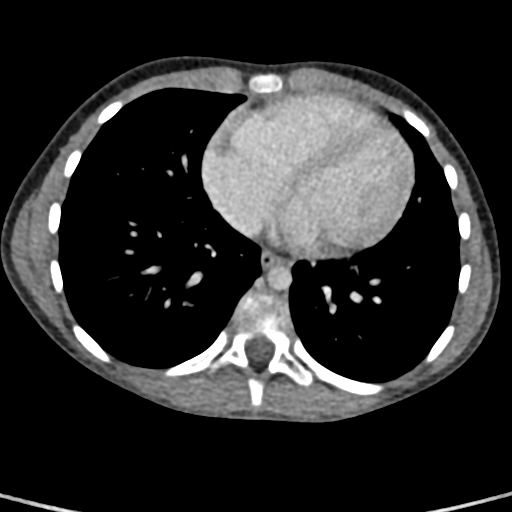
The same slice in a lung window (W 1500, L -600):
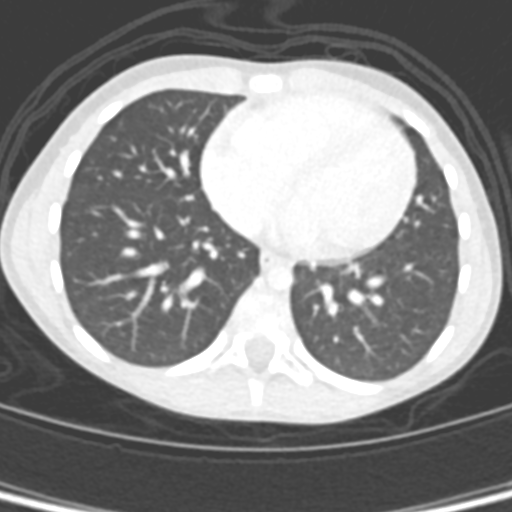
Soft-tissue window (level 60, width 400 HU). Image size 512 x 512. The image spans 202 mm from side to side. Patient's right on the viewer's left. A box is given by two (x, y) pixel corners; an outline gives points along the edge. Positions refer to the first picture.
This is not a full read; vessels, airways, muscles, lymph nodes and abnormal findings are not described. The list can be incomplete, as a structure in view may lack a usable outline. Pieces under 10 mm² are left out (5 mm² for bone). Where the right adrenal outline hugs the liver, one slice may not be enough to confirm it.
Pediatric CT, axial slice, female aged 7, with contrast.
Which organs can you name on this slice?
Spinal canal, right lung, left lung, heart and esophagus.
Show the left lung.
Outline (394, 118) (402, 120) (421, 135) (443, 173) (457, 221) (459, 272) (449, 318) (427, 352) (410, 369) (396, 377) (362, 381) (323, 365) (304, 346) (290, 308) (290, 289) (294, 283) (292, 269) (299, 262) (312, 270) (320, 264) (346, 264) (346, 271) (354, 272) (358, 278) (360, 266) (353, 259) (376, 246) (404, 216) (416, 185) (416, 160) (412, 146) with a hole (323, 283) (330, 284) (334, 291) (332, 298) (338, 305) (334, 316) (327, 313) (319, 289) with a hole (351, 289) (366, 297) (361, 304) (349, 300) (347, 294).
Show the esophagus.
At (261, 252)-(277, 266).
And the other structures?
Spinal canal: (246, 337)-(272, 364)
Right lung: outline (168, 88) (243, 97) (209, 136) (201, 153) (199, 177) (211, 208) (231, 229) (259, 249) (259, 274) (239, 296) (225, 324) (202, 351) (174, 365) (146, 367) (129, 363) (107, 351) (72, 312) (60, 267) (60, 220) (72, 176) (100, 129) (131, 102) with a hole (184, 151) (188, 153) (187, 174) (179, 162) with a hole (127, 219) (139, 224) (140, 235) (137, 238) (127, 234) (130, 229) with a hole (153, 263) (166, 263) (167, 266) (155, 276) (137, 273) with a hole (195, 269) (201, 269) (205, 277) (182, 294) (179, 287)
Heart: outline (291, 92) (329, 93) (362, 102) (380, 113) (407, 145) (412, 162) (411, 188) (398, 218) (376, 241) (354, 251) (330, 256) (290, 253) (245, 235) (231, 225) (211, 201) (204, 183) (202, 164) (206, 148) (219, 126) (232, 112) (250, 101)
Bones: (48, 203)-(60, 232); (51, 261)-(62, 291); (64, 151)-(80, 176); outline (75, 326) (82, 329) (99, 346) (108, 358) (106, 361) (94, 355) (82, 344) (76, 337) (74, 332); (98, 102)-(121, 122); outline (222, 332) (225, 333) (226, 341) (221, 350) (211, 359) (206, 367) (198, 371) (186, 374) (167, 374) (167, 372) (170, 369) (204, 352) (215, 342); (219, 333)-(251, 366); (249, 380)-(262, 405); (250, 74)-(281, 92); outline (272, 315) (277, 320) (277, 330) (282, 332) (289, 340) (287, 350) (288, 353) (300, 366) (310, 373) (311, 381) (307, 385) (297, 382) (285, 372) (271, 372) (269, 370) (269, 364) (275, 353) (275, 344) (263, 332) (258, 330) (258, 326) (259, 320) (262, 321) (266, 317); outline (297, 340) (300, 342) (304, 350) (311, 358) (329, 371) (344, 378) (365, 384) (379, 386) (380, 388) (374, 393) (357, 394) (342, 389) (328, 381) (321, 379) (308, 364) (294, 351) (294, 345); (404, 111)-(429, 136); (428, 326)-(453, 361); (444, 165)-(457, 188); (459, 213)-(470, 238); (459, 265)-(470, 292)
Skin surface: outline (176, 56) (209, 56) (253, 63) (323, 60) (353, 64) (380, 72) (403, 84) (439, 117) (467, 157) (485, 195) (495, 226) (501, 268) (499, 295) (489, 328) (477, 348) (454, 371) (398, 401) (335, 421) (296, 423) (206, 417) (159, 405) (113, 383) (67, 353) (36, 322) (14, 292) (1, 262) (1, 229) (20, 183) (60, 127) (97, 90) (137, 66)